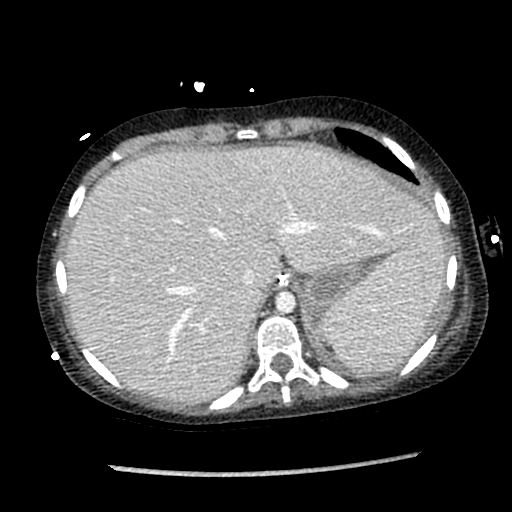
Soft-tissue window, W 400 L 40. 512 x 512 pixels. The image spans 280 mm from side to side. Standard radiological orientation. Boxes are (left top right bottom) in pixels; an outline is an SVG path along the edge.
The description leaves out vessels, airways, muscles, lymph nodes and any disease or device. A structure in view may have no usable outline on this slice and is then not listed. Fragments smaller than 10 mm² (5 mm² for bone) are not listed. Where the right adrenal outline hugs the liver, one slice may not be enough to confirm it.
Transverse CT slice, female aged 8, with intravenous and oral contrast.
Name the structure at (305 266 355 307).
Stomach.
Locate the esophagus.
At (273 267 294 289).
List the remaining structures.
- Liver: outline M274 145L311 148L365 166L417 200L433 215L442 235L444 267L431 313L427 314L424 263L415 247L405 245L312 273L298 270L281 255L251 313L238 373L224 392L201 403L177 404L130 389L82 340L70 312L67 295L69 241L85 200L105 176L143 156Z
- Spinal canal: (270 353 292 372)
- Spleen: outline M404 248L418 253L423 268L425 317L422 333L394 371L358 375L347 369L318 338L317 325L335 303L390 255Z
- Left lung: outline M339 128L358 132L379 143L409 170L413 178L408 179L399 173L383 167L372 159L354 150L338 138L336 130Z
- Bones: (56 262 66 292); (68 187 84 216); outline M85 349H88V351L91 354H93L110 371L117 382V385H114L105 379L92 367L84 355L83 351Z; outline M237 388L241 390V393L235 401L227 407L216 409L211 406L215 400L223 396L230 390Z; (238 130 256 137); outline M276 316L285 318L293 324L301 343L300 357L318 375L319 379L314 385L302 377L286 379L287 373L294 366L293 361L287 353L278 351L271 357L269 366L280 377V380L266 381L257 390L251 391L248 385L260 366L257 333L266 320Z; (282 386 289 401); (322 368 347 388); outline M385 138L396 143L409 156L414 165L413 167L406 165L399 159L384 141Z; outline M432 336L435 338V341L433 347L427 355L412 369L406 373H402L410 358Z; (434 193 449 222); (446 256 456 288)
- Skin surface: outline M318 95L361 100L390 112L408 124L446 163L465 192L474 214L495 233L497 247L487 265V316L481 336L467 361L442 382L391 401L318 415L220 425H179L148 419L114 409L80 389L64 372L50 348L38 309L36 269L51 208L85 150L112 128L149 112L171 108L248 106Z